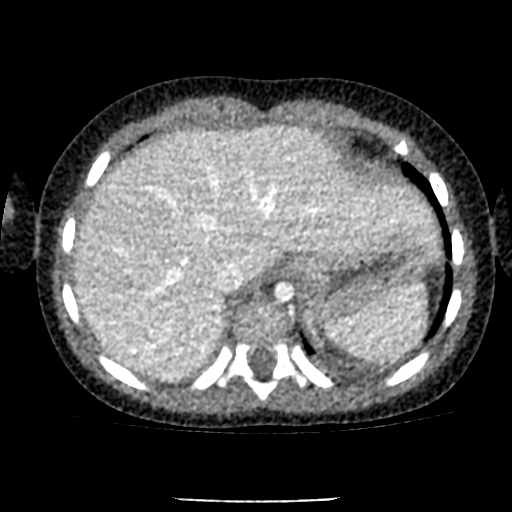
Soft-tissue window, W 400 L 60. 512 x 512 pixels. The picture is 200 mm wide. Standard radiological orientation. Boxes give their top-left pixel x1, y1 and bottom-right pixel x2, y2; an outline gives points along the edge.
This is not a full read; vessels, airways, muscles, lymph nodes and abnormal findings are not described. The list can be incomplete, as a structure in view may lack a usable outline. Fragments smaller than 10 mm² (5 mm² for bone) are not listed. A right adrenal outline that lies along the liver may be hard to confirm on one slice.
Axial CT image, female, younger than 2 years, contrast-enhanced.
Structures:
| Organ or tissue | Where |
|---|---|
| Spinal canal | x1=248 y1=343 x2=278 y2=373 |
| Left lung | outline [405, 165, 410, 166, 427, 183, 433, 197, 432, 200, 431, 197, 409, 175, 405, 173, 403, 169] |
| Heart | x1=362 y1=153 x2=388 y2=170 |
| Esophagus | x1=306 y1=266 x2=329 y2=287 |
| Liver | outline [262, 124, 294, 126, 313, 132, 330, 146, 338, 163, 354, 178, 398, 182, 413, 188, 427, 202, 437, 222, 442, 251, 438, 264, 432, 266, 427, 253, 402, 234, 393, 236, 376, 249, 351, 253, 325, 254, 288, 249, 230, 294, 223, 308, 221, 337, 211, 355, 195, 372, 180, 379, 158, 380, 126, 367, 101, 346, 82, 312, 77, 295, 76, 247, 92, 194, 121, 161, 152, 138, 181, 130, 226, 131] |
| Spleen | outline [413, 283, 425, 286, 426, 326, 418, 343, 398, 360, 385, 364, 367, 361, 342, 349, 326, 337, 323, 326, 327, 319, 350, 316, 384, 292] |
| Stomach | outline [396, 238, 403, 238, 422, 251, 429, 265, 425, 272, 411, 281, 376, 294, 351, 313, 330, 316, 319, 312, 318, 296, 330, 281, 329, 260, 378, 251] |
| Left adrenal gland | outline [309, 300, 311, 300, 316, 323, 320, 333, 328, 347, 328, 352, 326, 356, 322, 356, 317, 351, 311, 342, 304, 326, 303, 309, 307, 301] |
| Bones | x1=62 y1=218 x2=75 y2=252; x1=62 y1=284 x2=78 y2=322; x1=86 y1=152 x2=109 y2=185; x1=100 y1=356 x2=146 y2=389; outline [239, 344, 249, 346, 245, 353, 247, 365, 252, 372, 251, 378, 254, 381, 269, 383, 275, 379, 273, 371, 277, 364, 277, 351, 274, 347, 278, 344, 284, 344, 287, 348, 289, 360, 300, 376, 304, 377, 305, 375, 291, 356, 295, 346, 299, 346, 307, 360, 332, 384, 324, 388, 306, 378, 305, 383, 300, 386, 294, 376, 288, 375, 278, 379, 274, 388, 264, 399, 261, 399, 244, 377, 238, 374, 229, 377, 223, 386, 219, 385, 216, 380, 203, 389, 193, 387, 195, 381, 214, 363, 224, 346, 231, 353, 231, 357, 220, 376, 225, 377, 234, 361, 236, 348]; x1=387 y1=353 x2=427 y2=385; x1=395 y1=140 x2=407 y2=154; x1=429 y1=173 x2=447 y2=204; x1=445 y1=290 x2=461 y2=325; x1=452 y1=230 x2=464 y2=264 |
| Skin surface | outline [199, 75, 338, 78, 391, 92, 434, 119, 462, 149, 486, 190, 510, 210, 507, 214, 511, 240, 510, 273, 497, 284, 485, 331, 471, 362, 441, 397, 415, 411, 363, 423, 197, 432, 139, 419, 113, 409, 93, 396, 71, 374, 48, 333, 32, 281, 18, 273, 1, 272, 0, 239, 4, 208, 1, 203, 15, 189, 39, 184, 79, 131, 114, 101, 159, 82] |